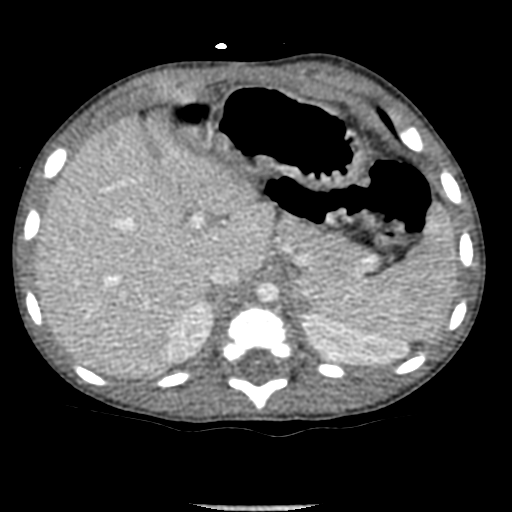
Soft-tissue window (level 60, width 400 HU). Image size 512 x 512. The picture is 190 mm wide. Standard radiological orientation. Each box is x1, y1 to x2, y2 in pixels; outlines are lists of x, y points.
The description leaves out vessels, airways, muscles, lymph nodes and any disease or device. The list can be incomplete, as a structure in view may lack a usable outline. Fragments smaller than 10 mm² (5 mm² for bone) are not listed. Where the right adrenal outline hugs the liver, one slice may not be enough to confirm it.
CT, axial slice, boy under 2 years old, IV and oral contrast given.
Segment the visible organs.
The liver is at outline [128, 113, 145, 114, 162, 138, 184, 152, 227, 162, 276, 212, 265, 262, 244, 277, 216, 286, 173, 318, 163, 337, 163, 355, 169, 366, 163, 374, 149, 380, 105, 375, 77, 361, 50, 329, 36, 284, 38, 233, 50, 194, 77, 150, 97, 132]. Right kidney: x1=165 y1=299 x2=213 y2=362. Large bowel: x1=169 y1=100 x2=212 y2=131; outline [383, 153, 402, 154, 412, 159, 426, 174, 433, 191, 421, 234, 407, 246, 394, 251, 381, 250, 360, 220, 335, 226, 318, 225, 278, 207, 259, 187, 265, 175, 274, 173, 284, 173, 319, 186, 352, 184, 363, 176, 371, 160]. Stomach at outline [252, 83, 283, 88, 350, 115, 360, 126, 366, 141, 366, 158, 359, 173, 343, 182, 317, 183, 279, 169, 243, 163, 226, 154, 212, 137, 216, 103, 230, 88]. The vertebral canal is at x1=239 y1=349 x2=277 y2=383. The pancreas is at outline [283, 214, 373, 251, 381, 260, 379, 266, 373, 271, 360, 275, 335, 273, 313, 267, 278, 234, 277, 223]. Spleen: outline [437, 202, 445, 208, 451, 224, 456, 283, 449, 311, 433, 337, 418, 340, 383, 333, 326, 313, 300, 295, 297, 279, 305, 272, 368, 277, 406, 260, 422, 243]. The left kidney is at outline [306, 310, 313, 310, 348, 324, 405, 341, 409, 344, 408, 353, 397, 361, 382, 365, 354, 365, 325, 359, 312, 348, 302, 330, 300, 318]. Bone: x1=24 y1=210 x2=40 y2=239; x1=26 y1=293 x2=41 y2=323; x1=44 y1=148 x2=66 y2=177; x1=76 y1=366 x2=103 y2=384; x1=159 y1=372 x2=187 y2=386; x1=224 y1=308 x2=289 y2=360; outline [231, 379, 244, 380, 258, 387, 276, 379, 284, 379, 286, 381, 286, 384, 283, 387, 274, 390, 265, 400, 263, 406, 259, 408, 242, 390, 236, 389, 230, 385, 229, 381]; x1=320 y1=363 x2=342 y2=377; x1=397 y1=354 x2=423 y2=373; x1=401 y1=128 x2=422 y2=150; x1=441 y1=172 x2=460 y2=202; x1=450 y1=302 x2=465 y2=329; x1=459 y1=233 x2=472 y2=265. The body surface (skin) is at outline [308, 53, 339, 56, 384, 78, 424, 115, 460, 167, 479, 216, 485, 251, 485, 278, 477, 315, 459, 349, 438, 373, 399, 401, 377, 411, 336, 420, 183, 423, 117, 409, 74, 388, 47, 363, 32, 342, 20, 316, 13, 283, 11, 247, 16, 211, 24, 183, 41, 148, 85, 101, 108, 85, 140, 70, 179, 61, 249, 62].